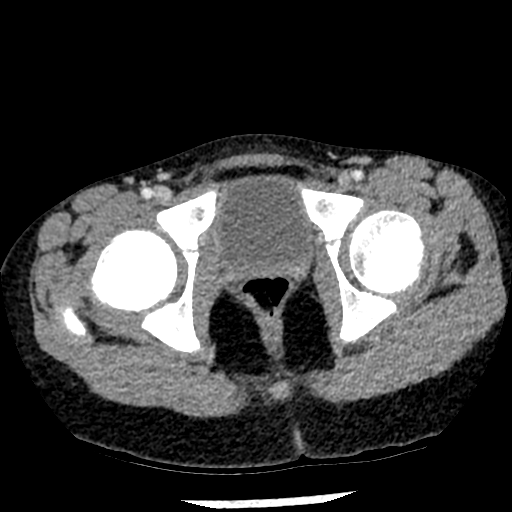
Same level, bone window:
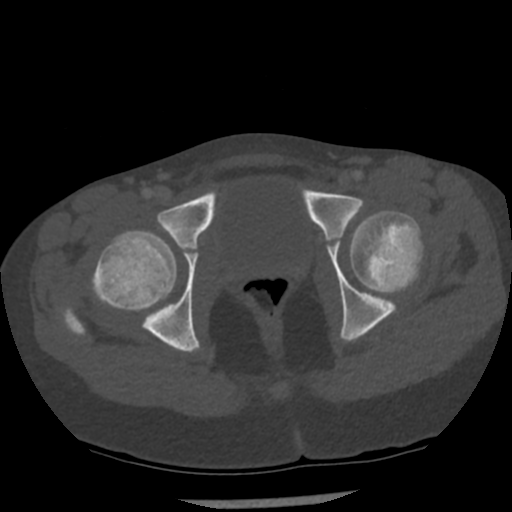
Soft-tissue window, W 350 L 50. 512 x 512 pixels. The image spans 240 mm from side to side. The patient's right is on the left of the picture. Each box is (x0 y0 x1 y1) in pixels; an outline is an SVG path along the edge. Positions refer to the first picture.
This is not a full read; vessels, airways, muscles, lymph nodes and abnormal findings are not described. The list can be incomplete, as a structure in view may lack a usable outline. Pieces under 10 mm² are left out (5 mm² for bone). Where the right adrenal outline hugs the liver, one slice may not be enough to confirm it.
Pediatric CT, axial slice, female, 7 years old, with intravenous contrast.
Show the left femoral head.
Outline M387 210L406 214L417 223L422 233L423 259L419 276L412 284L394 291H378L362 283L355 274L350 260V245L354 232L363 220Z.
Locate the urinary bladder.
Outline M264 175L288 176L295 180L308 225L309 253L305 259L288 265L225 270L220 264L215 231L222 190L236 178Z.
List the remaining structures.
- Rectum: outline M264 274H285L294 281V288L287 297L281 313L283 353L276 362L270 359L254 318L235 293V289L241 281Z
- Right femoral head: (63 307 85 335); outline M131 230L148 231L164 240L176 263V278L169 293L156 303L136 310L109 305L97 296L92 287V276L105 246L116 235Z
- Other bones: outline M210 191L216 195L214 216L207 228L198 236L197 248L194 250L198 256L192 285V320L199 347L188 352L163 342L143 328L142 323L149 313L169 303H175L181 297L188 277V263L183 250L157 221V215Z; outline M303 189L343 194L363 201L339 239L337 262L345 278L354 288L390 300L396 308L354 340L347 341L340 337L343 317L340 289L326 248L327 244L332 245L335 240L327 241L321 228L310 219L302 196Z
- Outer skin contour: outline M241 134H279L341 146L409 152L466 168L491 183L504 199L510 210V302L479 378L456 413L436 433L408 445L348 457L302 459L243 469L183 467L141 459L80 438L59 418L39 390L20 353L1 301V258L38 216L81 188L200 144Z